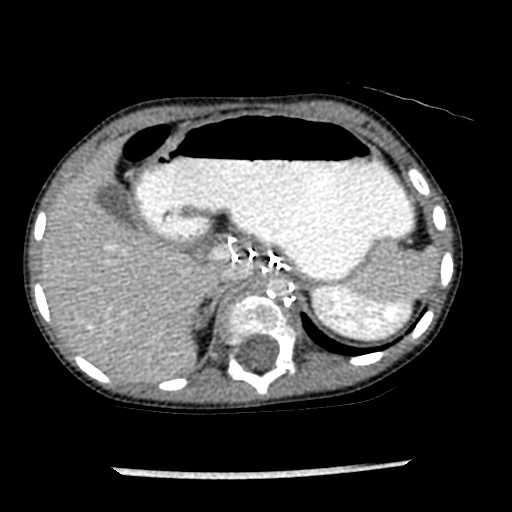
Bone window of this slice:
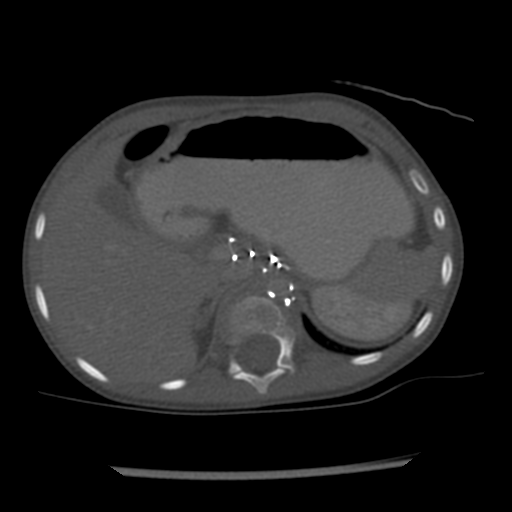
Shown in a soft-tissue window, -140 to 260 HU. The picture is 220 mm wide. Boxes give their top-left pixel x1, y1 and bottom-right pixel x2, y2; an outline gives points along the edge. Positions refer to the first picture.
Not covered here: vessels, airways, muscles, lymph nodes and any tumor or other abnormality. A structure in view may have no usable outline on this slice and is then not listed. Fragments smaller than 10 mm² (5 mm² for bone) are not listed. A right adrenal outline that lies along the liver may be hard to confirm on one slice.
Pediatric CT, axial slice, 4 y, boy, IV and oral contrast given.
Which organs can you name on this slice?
Liver, gallbladder, large intestine, stomach, right adrenal gland, spinal canal, left lung and left kidney.
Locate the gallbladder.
Outline [104, 180, 116, 180, 124, 188, 129, 198, 132, 214, 139, 229, 136, 229, 117, 218, 98, 200, 97, 187, 99, 183].
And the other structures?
- Liver: outline [124, 133, 128, 136, 114, 154, 113, 173, 95, 185, 95, 201, 112, 219, 136, 236, 213, 266, 218, 276, 218, 282, 200, 298, 191, 313, 189, 334, 197, 355, 195, 365, 182, 373, 159, 379, 115, 375, 70, 348, 58, 331, 44, 288, 44, 246, 53, 202, 94, 152]
- Large intestine: outline [194, 116, 201, 117, 190, 120, 176, 129, 129, 176, 127, 185, 117, 176, 115, 167, 116, 157, 132, 134, 153, 124]; outline [383, 148, 394, 158, 400, 166, 404, 180, 400, 178, 392, 167, 382, 149]; outline [419, 201, 421, 202, 423, 209, 430, 241, 429, 243, 424, 244, 419, 249, 412, 246, 403, 247, 402, 243, 412, 235, 416, 228, 418, 220]
- Stomach: outline [258, 110, 331, 120, 366, 139, 379, 151, 411, 202, 414, 223, 410, 233, 403, 237, 379, 237, 349, 275, 327, 282, 310, 279, 276, 247, 242, 232, 227, 211, 221, 210, 206, 236, 191, 247, 157, 238, 135, 204, 131, 190, 135, 173, 185, 125, 214, 116]
- Right adrenal gland: outline [224, 292, 216, 301, 209, 319, 202, 328, 198, 330, 196, 329, 199, 313, 206, 306, 212, 303, 218, 295]
- Spinal canal: x1=239 y1=336 x2=277 y2=369
- Left lung: outline [304, 316, 317, 330, 329, 339, 343, 346, 355, 348, 362, 351, 354, 354, 341, 353, 332, 351, 320, 345, 310, 336, 306, 330, 303, 321]
- Left kidney: outline [327, 285, 344, 286, 373, 300, 410, 300, 413, 304, 404, 323, 393, 333, 376, 340, 357, 339, 336, 332, 316, 313, 312, 293, 315, 289]
- Skeleton: x1=34 y1=212 x2=46 y2=240; x1=35 y1=284 x2=49 y2=321; x1=75 y1=356 x2=109 y2=382; x1=159 y1=378 x2=186 y2=390; outline [249, 296, 266, 298, 277, 306, 285, 319, 284, 324, 292, 330, 294, 338, 290, 359, 294, 369, 293, 372, 286, 369, 268, 384, 265, 393, 259, 393, 255, 387, 242, 379, 234, 379, 228, 371, 232, 359, 244, 371, 259, 377, 277, 367, 276, 360, 280, 346, 274, 337, 269, 333, 262, 333, 260, 330, 253, 332, 248, 330, 240, 333, 235, 329, 232, 330, 236, 325, 231, 322, 234, 308, 236, 304]; x1=351 y1=352 x2=382 y2=365; x1=409 y1=169 x2=429 y2=194; x1=412 y1=311 x2=432 y2=338; x1=433 y1=206 x2=445 y2=229; x1=440 y1=253 x2=452 y2=285
- Outer skin contour: outline [296, 94, 338, 95, 377, 111, 415, 150, 449, 201, 461, 237, 462, 266, 453, 301, 434, 338, 418, 355, 381, 381, 348, 395, 315, 401, 201, 413, 175, 412, 110, 399, 82, 383, 44, 339, 30, 310, 24, 286, 23, 247, 28, 219, 36, 197, 54, 167, 103, 120, 141, 102, 184, 96, 264, 98]